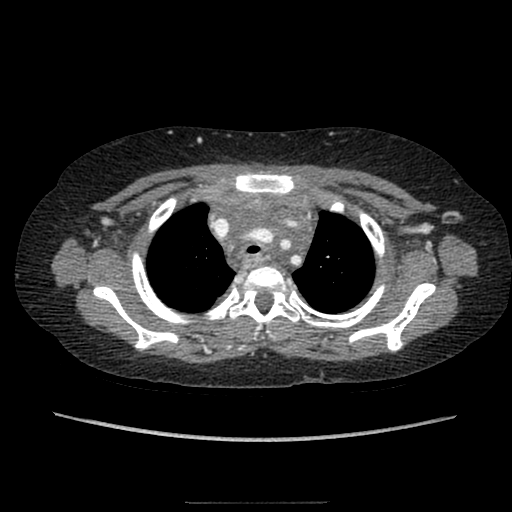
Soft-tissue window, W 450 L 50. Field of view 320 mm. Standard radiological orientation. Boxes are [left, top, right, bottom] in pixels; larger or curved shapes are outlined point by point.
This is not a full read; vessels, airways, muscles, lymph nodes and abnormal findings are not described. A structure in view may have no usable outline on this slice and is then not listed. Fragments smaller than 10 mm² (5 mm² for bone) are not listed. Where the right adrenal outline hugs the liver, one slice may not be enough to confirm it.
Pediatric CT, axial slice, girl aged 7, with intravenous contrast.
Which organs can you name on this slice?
Spinal canal, right lung, left lung and esophagus.
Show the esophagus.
At [240, 257, 265, 269].
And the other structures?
- Spinal canal: outline 261,292 268,292 271,294 272,297 272,303 270,307 266,310 259,309 255,302 257,294
- Right lung: outline 201,203 208,208 207,227 234,273 225,290 207,309 188,312 169,306 158,296 148,276 147,257 161,226 178,212
- Left lung: outline 321,212 338,214 359,227 369,242 373,256 374,273 368,291 356,304 335,313 314,308 300,292 292,276 304,263
- Bones: outline 101,286 108,287 115,294 122,309 138,325 152,332 172,333 177,337 177,341 173,342 164,339 151,343 144,348 136,347 139,337 135,328 119,314 111,303 103,298 99,298 94,294 94,289 96,287; outline 135,255 140,259 145,273 145,277 154,295 166,308 176,315 180,321 175,323 159,317 142,300 135,286 132,271 132,261; outline 169,199 173,199 175,201 175,205 171,213 158,226 151,229 149,226 150,218 156,210; outline 234,288 237,290 239,297 232,304 233,306 244,299 247,290 252,289 256,293 253,302 263,316 270,311 274,303 274,292 281,292 289,303 289,297 293,290 313,310 328,315 340,315 355,311 377,289 382,288 383,290 375,305 360,320 346,327 318,326 308,322 301,316 293,321 285,316 276,315 268,321 258,322 247,314 240,314 232,318 228,311 223,317 212,319 210,312; outline 254,174 289,176 292,181 293,187 285,193 272,191 242,191 236,187 236,178 238,176; outline 264,267 274,268 281,275 283,282 278,282 272,287 261,286 252,282 248,282 247,284 246,283 248,278 247,277 253,270; [331, 202, 343, 211]; outline 423,283 432,284 435,289 423,300 419,305 415,315 400,332 399,338 402,344 399,348 392,350 388,347 388,337 384,332 374,333 350,341 349,337 355,332 363,329 379,327 389,323 396,318 403,310 408,298 413,291; outline 362,214 371,218 379,227 383,238 382,245 384,251 382,253 380,253 375,248 364,231 360,223 360,216
- Skin surface: outline 168,126 262,132 351,126 395,134 432,150 497,210 510,233 510,297 501,315 488,331 456,355 419,373 389,381 268,389 206,389 125,379 87,366 34,321 18,298 14,268 22,230 36,205 77,158 117,138